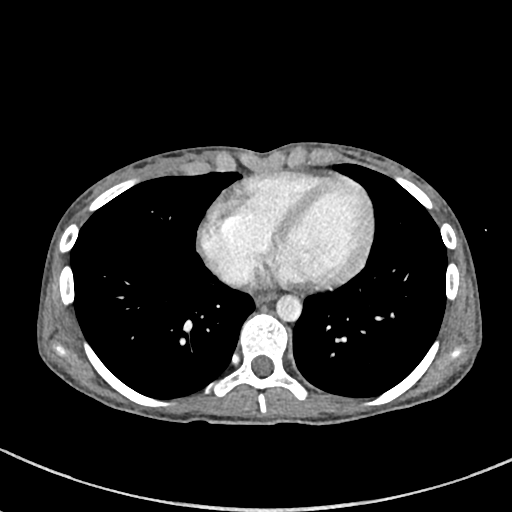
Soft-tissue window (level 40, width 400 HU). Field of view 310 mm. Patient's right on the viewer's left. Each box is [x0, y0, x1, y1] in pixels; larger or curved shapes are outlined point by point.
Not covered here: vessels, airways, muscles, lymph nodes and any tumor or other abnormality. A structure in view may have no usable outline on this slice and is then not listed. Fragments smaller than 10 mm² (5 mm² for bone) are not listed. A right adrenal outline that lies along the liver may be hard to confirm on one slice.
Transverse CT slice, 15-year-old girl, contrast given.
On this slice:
Spinal canal: [252, 356, 273, 377]
Right lung: outline 211,172 234,172 239,177 224,187 203,212 195,229 193,247 204,266 222,284 251,297 253,309 239,328 227,366 214,379 186,395 151,397 118,378 88,342 74,306 74,272 70,255 80,229 88,219 133,186 167,176 203,176 with a hole 188,317 194,322 190,333 193,353 187,343 181,346 177,341 185,334 181,326
Left lung: outline 339,164 355,164 378,172 409,193 438,228 447,258 445,307 433,342 398,383 368,397 340,395 317,387 301,373 294,358 294,327 302,314 304,301 309,296 333,292 350,281 366,266 374,243 376,216 372,199 361,183 335,168 with a hole 342,335 348,340 344,344 335,343 333,339
Heart: outline 286,168 329,170 352,180 364,190 372,211 371,244 365,263 346,281 312,293 283,288 242,291 222,280 205,263 196,246 198,230 214,202 231,186 254,174
Esophagus: [255, 292, 277, 307]
Right breast: outline 158,156 183,157 186,158 186,161 182,163 151,169 132,175 118,181 95,197 91,197 90,195 93,189 112,174 142,160
Bones: [56, 346, 65, 354]; [59, 224, 77, 251]; [59, 267, 73, 304]; outline 85,344 92,350 102,364 123,384 145,397 155,401 163,402 166,405 143,405 131,400 120,393 111,386 93,366 85,351; outline 130,180 133,181 132,185 99,207 93,210 90,209 91,204 101,194 118,184; outline 261,314 271,316 283,326 287,339 281,355 282,367 303,388 306,392 305,397 301,400 283,386 259,388 248,383 235,385 222,396 218,396 212,387 207,393 206,388 211,383 220,382 241,367 244,362 241,344 242,331 249,320 with a hole 259,354 265,354 274,363 273,373 264,379 256,377 250,367 252,359; [233, 356, 237, 361]; [258, 394, 266, 412]; outline 436,342 438,344 438,347 433,359 426,370 411,386 398,396 385,403 369,404 369,402 372,402 377,399 405,379 422,361 431,347; outline 398,178 411,182 419,188 428,197 431,202 431,207 429,208 421,203 398,182; [441, 224, 456, 248]; [446, 264, 459, 299]; [453, 350, 459, 355]
Skin surface: outline 298,142 352,146 393,160 423,179 455,215 467,240 475,269 482,335 474,362 451,389 411,407 337,424 175,422 129,413 96,401 71,386 45,363 36,339 44,264 59,221 82,193 119,168 162,152 198,146 265,151